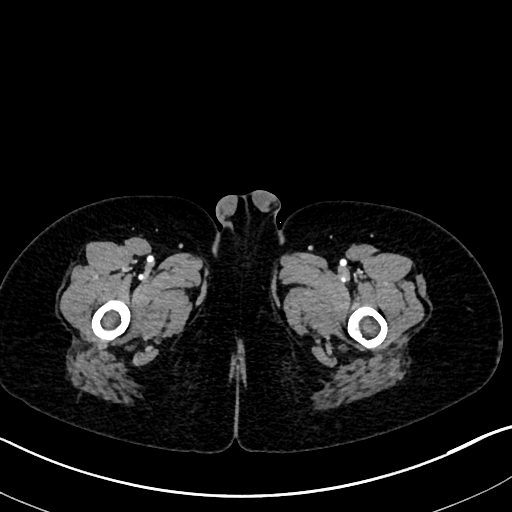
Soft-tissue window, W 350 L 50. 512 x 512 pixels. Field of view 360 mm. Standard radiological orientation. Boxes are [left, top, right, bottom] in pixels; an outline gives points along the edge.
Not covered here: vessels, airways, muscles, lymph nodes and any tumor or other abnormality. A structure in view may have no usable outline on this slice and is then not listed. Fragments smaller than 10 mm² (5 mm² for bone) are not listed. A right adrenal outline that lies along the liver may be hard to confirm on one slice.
Axial CT, boy aged 13, contrast given.
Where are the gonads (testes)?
At [216, 195, 237, 219]; [251, 190, 276, 210].
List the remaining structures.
Bones: [91, 300, 130, 340]; [347, 306, 387, 347]
Skin surface: outline 258,191 274,196 283,215 317,202 353,200 414,212 452,234 482,268 501,313 501,354 487,382 457,405 404,429 343,447 291,455 252,451 236,445 216,453 174,453 129,445 46,417 1,388 1,277 45,228 78,208 119,196 174,196 212,210 224,195